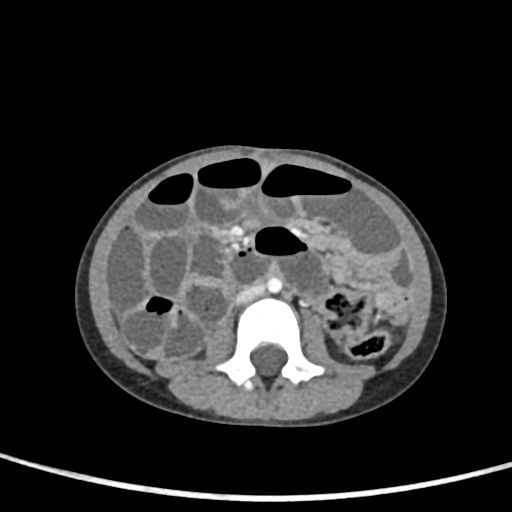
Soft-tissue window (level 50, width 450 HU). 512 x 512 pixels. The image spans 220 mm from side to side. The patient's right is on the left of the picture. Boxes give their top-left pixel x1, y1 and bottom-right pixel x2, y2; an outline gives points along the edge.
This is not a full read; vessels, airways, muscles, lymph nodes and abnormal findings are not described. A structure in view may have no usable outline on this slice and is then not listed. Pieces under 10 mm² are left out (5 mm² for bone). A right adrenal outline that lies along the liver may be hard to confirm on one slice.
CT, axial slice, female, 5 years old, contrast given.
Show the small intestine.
Outline [243, 155, 260, 155, 327, 170, 345, 176, 367, 190, 391, 214, 403, 235, 414, 273, 411, 298, 395, 302, 385, 311, 382, 320, 372, 323, 375, 297, 371, 292, 332, 283, 320, 296, 308, 300, 286, 287, 273, 273, 235, 294, 231, 308, 196, 354, 170, 361, 144, 359, 122, 337, 106, 300, 103, 268, 110, 241, 137, 201, 161, 177].
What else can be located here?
- Large intestine: outline [335, 288, 349, 288, 371, 296, 373, 306, 364, 332, 367, 335, 386, 329, 391, 334, 392, 341, 385, 353, 368, 360, 353, 360, 345, 356, 337, 347, 318, 312, 319, 304]; x1=387 y1=302 x2=408 y2=326
- Bones: outline [266, 299, 282, 301, 289, 306, 297, 322, 301, 353, 310, 363, 322, 367, 322, 373, 294, 383, 282, 375, 282, 369, 288, 361, 287, 352, 278, 343, 263, 341, 249, 353, 249, 360, 255, 370, 248, 378, 250, 388, 243, 383, 239, 385, 225, 371, 217, 369, 217, 366, 231, 359, 236, 351, 238, 325, 244, 311]
- Skin surface: outline [219, 148, 298, 151, 333, 159, 388, 188, 423, 227, 438, 256, 445, 279, 445, 320, 431, 360, 419, 377, 396, 398, 356, 418, 326, 427, 221, 424, 171, 413, 134, 397, 112, 381, 93, 359, 82, 338, 75, 308, 76, 275, 92, 231, 117, 197, 142, 177, 185, 155]